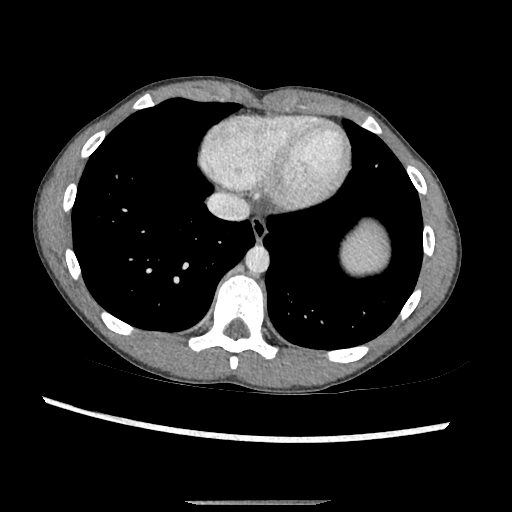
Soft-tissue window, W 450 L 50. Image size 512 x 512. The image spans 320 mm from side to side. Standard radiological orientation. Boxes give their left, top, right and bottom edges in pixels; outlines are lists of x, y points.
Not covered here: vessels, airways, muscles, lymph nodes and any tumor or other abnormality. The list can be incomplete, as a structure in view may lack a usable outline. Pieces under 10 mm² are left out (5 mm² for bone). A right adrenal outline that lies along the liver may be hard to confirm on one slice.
CT, axial slice, 10-year-old boy, contrast-enhanced.
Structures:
[{"structure": "vertebral canal", "location": ["left=226, top=319, right=246, bottom=338"]},
{"structure": "right lung", "location": ["outline (171, 98) (222, 104) (231, 102) (238, 106) (203, 130) (197, 141) (195, 166) (212, 186) (203, 200) (208, 212) (226, 222) (247, 221) (254, 241) (220, 277) (211, 302) (198, 321) (178, 331) (161, 331) (131, 325) (113, 315) (94, 298) (74, 251) (72, 209) (86, 164) (106, 137) (135, 112)"]},
{"structure": "left lung", "location": ["outline (345, 120) (374, 134) (399, 161) (413, 185) (421, 211) (421, 264) (409, 296) (395, 318) (378, 335) (350, 347) (317, 349) (289, 341) (280, 334) (268, 314) (266, 273) (270, 267) (270, 252) (264, 246) (264, 239) (270, 232) (266, 225) (269, 217) (315, 208) (338, 193) (352, 169) (352, 144) (343, 123) with a hole (364, 213) (376, 215) (386, 224) (392, 237) (394, 255) (390, 267) (381, 276) (350, 280) (335, 263) (335, 245) (339, 236)"]},
{"structure": "heart", "location": ["outline (240, 111) (314, 115) (338, 124) (347, 136) (351, 152) (349, 171) (338, 190) (330, 198) (302, 209) (266, 213) (240, 195) (216, 187) (197, 164) (199, 144) (212, 125)"]},
{"structure": "esophagus", "location": ["left=252, top=216, right=267, bottom=241"]},
{"structure": "spleen", "location": ["left=341, top=220, right=388, bottom=274"]},
{"structure": "bone", "location": ["left=63, top=184, right=76, bottom=210", "left=65, top=249, right=80, bottom=278", "outline (101, 131) (104, 132) (103, 139) (90, 154) (83, 157) (81, 151) (84, 144) (94, 134)", "outline (104, 312) (129, 325) (132, 328) (131, 331) (125, 335) (119, 334) (111, 330) (102, 319) (101, 315)", "left=133, top=94, right=153, bottom=108", "outline (238, 275) (252, 279) (261, 291) (263, 318) (260, 333) (261, 338) (277, 350) (272, 358) (266, 358) (252, 349) (233, 352) (221, 346) (212, 346) (196, 351) (189, 345) (191, 338) (202, 336) (212, 328) (219, 289) (230, 278) with a hole (237, 316) (249, 328) (251, 334) (247, 339) (233, 340) (222, 333) (224, 326)", "left=230, top=356, right=238, bottom=369", "left=328, top=346, right=367, bottom=362", "left=362, top=116, right=381, bottom=133", "outline (417, 290) (420, 291) (420, 299) (417, 305) (407, 317) (402, 319) (402, 308) (410, 296)", "outline (408, 166) (414, 167) (423, 176) (426, 183) (425, 193) (421, 193) (418, 191) (412, 182) (407, 171)", "left=423, top=226, right=434, bottom=255"]},
{"structure": "body surface (skin)", "location": ["outline (186, 76) (217, 76) (263, 89) (305, 86) (355, 98) (380, 114) (440, 182) (453, 212) (461, 244) (460, 267) (453, 289) (442, 307) (412, 337) (357, 377) (328, 389) (300, 395) (263, 393) (227, 384) (175, 383) (139, 369) (109, 347) (72, 309) (48, 274) (36, 247) (32, 218) (38, 188) (53, 161) (87, 124) (135, 91) (154, 82)"]}]